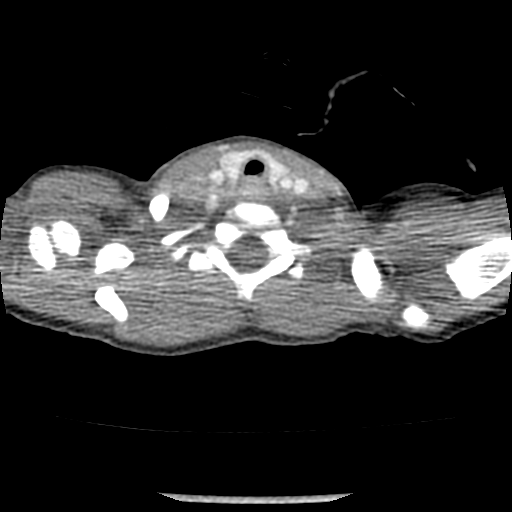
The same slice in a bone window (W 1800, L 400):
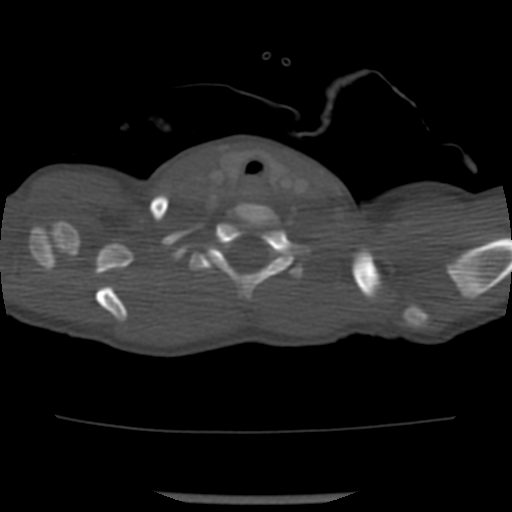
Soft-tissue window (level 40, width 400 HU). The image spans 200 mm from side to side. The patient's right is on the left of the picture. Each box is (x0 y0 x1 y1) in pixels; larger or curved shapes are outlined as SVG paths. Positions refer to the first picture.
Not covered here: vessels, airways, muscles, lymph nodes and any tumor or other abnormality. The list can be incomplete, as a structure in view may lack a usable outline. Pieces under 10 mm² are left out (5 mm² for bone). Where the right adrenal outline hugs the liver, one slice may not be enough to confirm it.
Axial CT image, male, 3 years old, with intravenous and oral contrast.
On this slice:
Spinal canal: (228 236 268 274)
Esophagus: (236 177 270 201)
Bones: (29 221 79 270); (94 243 133 274); outline M106 285L113 287L114 292L123 303L127 311V316L123 321L118 320L107 310L104 309L95 299V294L98 288Z; (149 194 168 220); (162 230 190 245); (175 247 185 258); outline M273 230H283L293 244L307 247L309 251L295 254L293 261L285 269L259 283L251 291L249 298L243 295L240 296L238 292L240 288L216 265H212L210 268L212 270L191 269L189 266V260L193 253L204 254L207 251V247L212 245L221 250L228 264L238 274L257 272L279 255L271 253L270 246L261 237L263 233Z; (215 223 242 247); (234 203 277 226); (290 262 304 277); (352 248 381 298); (403 305 428 326); outline M502 236L509 238L511 246V265L508 275L488 290L473 298L463 296L447 272V265L453 263L467 250L482 245L490 238Z
Skin surface: outline M234 136L262 138L293 148L322 165L352 193L364 199L420 182L497 194L510 205L507 209L511 232V278L507 300L510 304L485 323L436 342L355 335L309 345L242 343L174 356L136 353L40 327L18 318L1 304L4 300L0 239L5 210L1 206L32 175L51 166L65 164L100 166L141 175L194 146Z